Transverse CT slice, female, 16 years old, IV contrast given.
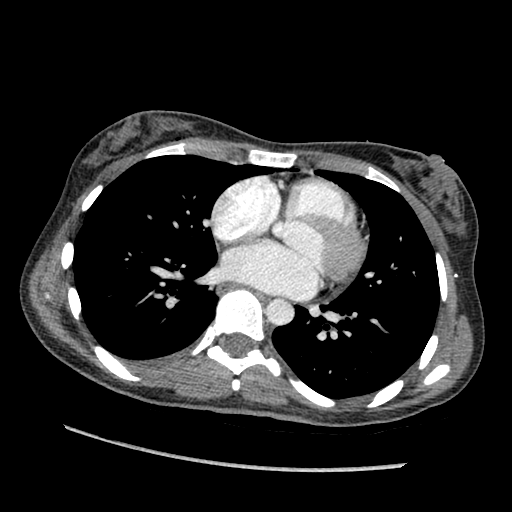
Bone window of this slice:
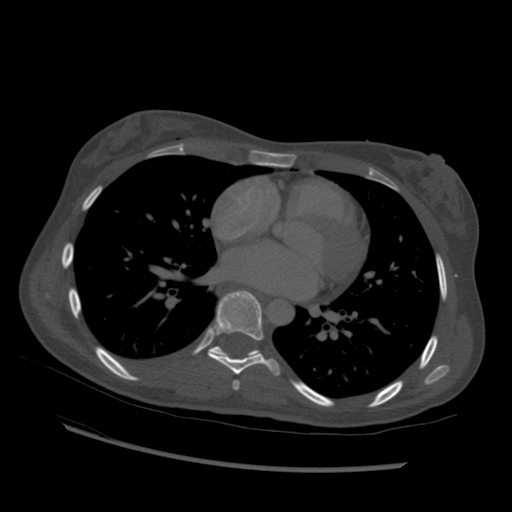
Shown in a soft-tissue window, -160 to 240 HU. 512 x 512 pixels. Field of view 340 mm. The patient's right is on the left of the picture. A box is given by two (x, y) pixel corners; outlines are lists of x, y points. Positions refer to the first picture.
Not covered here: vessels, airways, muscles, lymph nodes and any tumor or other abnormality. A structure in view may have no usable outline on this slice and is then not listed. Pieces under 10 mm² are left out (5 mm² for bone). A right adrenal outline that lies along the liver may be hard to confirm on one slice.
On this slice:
Spinal canal at outline (233, 332) (242, 334) (249, 339) (250, 347) (248, 351) (244, 354) (235, 355) (227, 352) (222, 347) (222, 342) (224, 338) (228, 334). Right lung: outline (169, 155) (201, 156) (235, 166) (265, 166) (272, 171) (239, 179) (228, 186) (215, 200) (209, 216) (202, 221) (211, 232) (217, 259) (205, 273) (192, 281) (207, 286) (217, 297) (212, 320) (191, 343) (177, 351) (159, 357) (131, 359) (106, 349) (86, 325) (74, 280) (74, 241) (86, 212) (108, 184) (142, 160) with a hole (152, 266) (179, 270) (184, 277) (181, 280) (162, 280) (151, 271) with a hole (168, 295) (177, 300) (172, 308) (164, 302). The left lung is at outline (324, 171) (352, 174) (378, 182) (407, 203) (433, 251) (439, 289) (433, 327) (416, 359) (381, 387) (345, 397) (329, 397) (313, 389) (300, 378) (272, 340) (277, 328) (287, 326) (296, 317) (298, 307) (309, 315) (306, 326) (313, 318) (323, 320) (314, 335) (320, 342) (336, 340) (340, 333) (347, 338) (353, 335) (339, 325) (356, 320) (358, 313) (355, 310) (342, 313) (329, 306) (359, 276) (368, 257) (370, 224) (358, 200) (347, 189) (325, 177) with a hole (370, 269) (376, 274) (365, 282) (361, 274) with a hole (369, 317) (376, 317) (389, 333) (385, 334) (371, 324) (367, 320). Heart: outline (280, 172) (312, 174) (334, 183) (355, 201) (367, 222) (368, 244) (363, 261) (347, 286) (327, 302) (303, 303) (231, 280) (217, 282) (212, 277) (218, 251) (210, 221) (217, 198) (237, 182). Esophagus: (216, 282)-(236, 295). The right breast is at outline (158, 110) (203, 116) (219, 122) (222, 128) (215, 136) (191, 135) (116, 157) (86, 184) (75, 183) (70, 178) (69, 170) (74, 159) (95, 135) (130, 115). Left breast at outline (347, 142) (376, 143) (418, 151) (427, 156) (440, 156) (461, 180) (475, 211) (477, 238) (472, 253) (462, 258) (453, 256) (430, 209) (388, 170) (342, 153) (341, 147). Skeleton: outline (67, 243) (70, 243) (72, 245) (73, 256) (69, 265) (65, 268) (61, 263) (61, 254) (64, 246); outline (70, 288) (73, 288) (76, 291) (79, 298) (80, 309) (77, 318) (72, 313) (69, 305) (68, 291); (82, 186)-(101, 209); outline (96, 347) (100, 347) (105, 350) (117, 360) (131, 375) (135, 376) (138, 379) (124, 379) (110, 371) (99, 360) (96, 355); outline (181, 143) (184, 145) (183, 153) (165, 153) (160, 155) (147, 156) (155, 150); outline (237, 290) (248, 291) (259, 302) (262, 310) (261, 330) (263, 337) (256, 340) (240, 331) (229, 333) (223, 331) (215, 335) (207, 346) (194, 354) (193, 351) (201, 342) (207, 330) (215, 323) (217, 307) (220, 300) (226, 294); outline (214, 346) (219, 346) (231, 358) (246, 357) (248, 352) (256, 349) (265, 359) (272, 358) (277, 363) (279, 366) (279, 374) (275, 375) (263, 364) (254, 364) (248, 366) (238, 374) (236, 374) (223, 364) (211, 358) (207, 354) (208, 350); (232, 380)-(239, 389); outline (252, 150) (260, 150) (265, 152) (281, 154) (294, 154) (295, 158) (292, 164) (288, 167) (262, 165) (253, 163) (251, 161) (250, 152); outline (291, 380) (303, 383) (318, 394) (331, 400) (333, 402) (333, 405) (321, 406) (314, 403) (302, 395) (293, 386); outline (369, 168) (374, 169) (392, 181) (397, 186) (398, 190) (380, 181) (366, 177); outline (399, 380) (401, 380) (403, 383) (402, 386) (393, 397) (377, 406) (368, 406) (381, 390); outline (432, 336) (437, 337) (437, 345) (435, 351) (427, 364) (423, 368) (420, 368) (419, 364) (422, 353); outline (442, 364) (448, 366) (448, 371) (439, 379) (429, 384) (424, 383) (426, 377) (437, 366); outline (437, 254) (442, 259) (445, 270) (445, 278) (447, 283) (447, 294) (445, 299) (442, 298) (440, 290) (438, 268) (436, 263). The outer skin contour is at outline (148, 110) (198, 114) (274, 142) (377, 142) (425, 154) (440, 154) (467, 190) (477, 217) (473, 275) (483, 315) (484, 345) (477, 369) (467, 384) (449, 400) (407, 419) (333, 429) (265, 417) (151, 405) (97, 385) (56, 358) (37, 338) (22, 310) (20, 279) (24, 265) (58, 202) (80, 150) (111, 124).